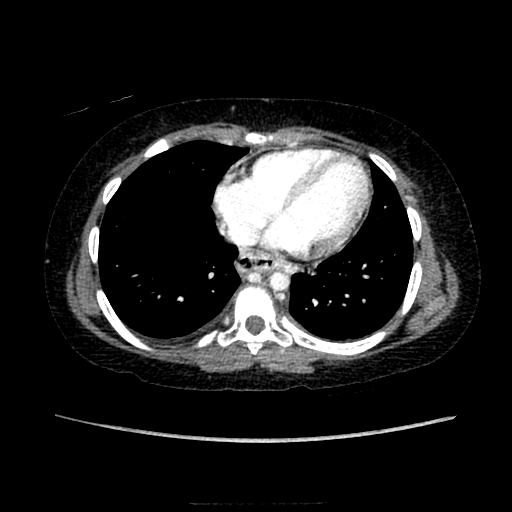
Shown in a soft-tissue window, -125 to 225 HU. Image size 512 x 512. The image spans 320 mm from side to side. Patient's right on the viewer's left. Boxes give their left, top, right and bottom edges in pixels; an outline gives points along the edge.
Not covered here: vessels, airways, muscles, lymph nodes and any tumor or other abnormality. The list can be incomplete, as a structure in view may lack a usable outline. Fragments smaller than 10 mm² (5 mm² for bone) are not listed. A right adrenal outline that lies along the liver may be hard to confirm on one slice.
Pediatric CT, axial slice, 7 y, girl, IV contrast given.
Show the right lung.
Outline (194, 140) (246, 150) (225, 171) (215, 186) (209, 205) (217, 234) (237, 250) (232, 265) (239, 283) (221, 310) (193, 331) (174, 337) (153, 337) (124, 322) (102, 287) (98, 261) (100, 228) (111, 198) (138, 167) (162, 152).
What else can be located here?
- Spinal canal: left=246, top=317, right=263, bottom=333
- Left lung: outline (373, 165) (395, 187) (409, 222) (412, 259) (405, 292) (391, 317) (377, 329) (360, 337) (323, 337) (308, 330) (291, 314) (292, 277) (299, 273) (314, 276) (318, 266) (340, 252) (359, 231) (374, 196)
- Heart: outline (304, 144) (345, 150) (357, 156) (368, 168) (371, 198) (356, 232) (340, 249) (314, 260) (279, 257) (238, 240) (223, 224) (214, 205) (214, 191) (219, 180) (230, 167) (253, 152)
- Esophagus: outline (249, 254) (266, 256) (273, 259) (275, 262) (274, 268) (270, 270) (241, 270) (237, 265) (237, 261) (241, 256)
- Bones: outline (94, 228) (97, 228) (98, 230) (98, 242) (97, 257) (93, 261) (89, 252) (88, 239) (90, 232); outline (98, 292) (102, 292) (104, 294) (109, 305) (123, 326) (145, 347) (142, 348) (134, 345) (125, 339) (115, 329) (99, 306) (97, 300); left=103, top=178, right=120, bottom=202; left=145, top=139, right=167, bottom=156; left=199, top=332, right=215, bottom=346; outline (246, 288) (259, 288) (269, 297) (277, 326) (290, 335) (291, 332) (282, 324) (281, 320) (284, 317) (306, 334) (332, 343) (350, 343) (378, 333) (383, 335) (371, 347) (354, 354) (320, 351) (301, 345) (293, 337) (287, 346) (268, 339) (254, 340) (253, 343) (261, 344) (255, 353) (252, 353) (247, 341) (240, 339) (227, 345) (221, 345) (218, 336) (233, 326) (236, 299) (239, 293) with a hole (255, 314) (263, 318) (265, 328) (253, 336) (244, 324) (249, 315); left=246, top=134, right=265, bottom=143; left=370, top=154, right=395, bottom=179; outline (416, 263) (419, 264) (421, 268) (421, 278) (415, 297) (410, 307) (404, 313) (404, 299) (406, 296) (412, 269); outline (408, 208) (414, 210) (420, 219) (421, 232) (420, 236) (417, 239) (414, 237) (412, 232) (412, 227) (408, 217)
- Skin surface: outline (201, 98) (308, 98) (352, 104) (385, 114) (424, 139) (445, 163) (461, 192) (479, 255) (479, 298) (473, 317) (459, 340) (439, 359) (412, 371) (334, 389) (277, 392) (186, 391) (158, 387) (103, 369) (80, 356) (56, 325) (44, 285) (44, 246) (58, 196) (80, 158) (111, 128) (151, 108)